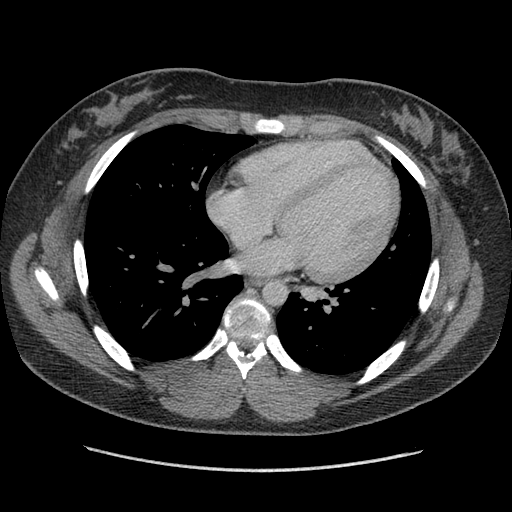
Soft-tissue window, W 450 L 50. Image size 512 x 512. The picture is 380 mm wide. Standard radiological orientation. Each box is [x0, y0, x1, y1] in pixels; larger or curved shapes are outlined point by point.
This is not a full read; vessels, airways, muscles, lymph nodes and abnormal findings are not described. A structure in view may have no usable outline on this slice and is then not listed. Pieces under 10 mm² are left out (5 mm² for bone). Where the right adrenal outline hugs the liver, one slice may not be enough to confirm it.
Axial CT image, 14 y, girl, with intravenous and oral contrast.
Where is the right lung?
Outline 177,124 204,132 250,136 254,140 248,147 228,157 212,173 203,194 205,213 225,239 227,255 210,265 199,261 199,268 184,277 180,288 184,291 203,280 220,280 234,275 241,278 243,286 227,302 213,334 198,349 181,357 156,361 131,353 109,329 90,288 84,234 92,195 114,159 137,138 with a hole 206,164 208,169 200,188 194,192 189,182 197,180 with a hole 158,256 176,270 168,274 155,269 with a hole 186,293 190,296 190,305 173,318 171,315 with a hole 202,295 210,299 207,302 194,299 with a hole 160,306 162,309 142,330 142,323.
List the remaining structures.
- Spinal canal: [237, 337, 255, 349]
- Left lung: outline 394,160 417,183 429,219 429,263 415,307 388,347 363,367 347,373 315,371 294,360 285,349 276,318 292,293 306,302 315,304 319,301 329,316 332,309 340,304 332,291 361,274 386,249 392,252 396,248 392,239 400,220 402,189 392,164
- Heart: outline 348,137 360,138 380,151 389,162 398,184 399,212 381,252 357,274 326,284 263,278 244,271 204,207 202,192 210,178 233,154 252,144 280,138
- Esophagus: [246, 277, 266, 286]
- Right breast: outline 172,69 213,74 219,81 220,90 209,99 165,107 131,121 92,149 62,177 55,178 47,172 39,155 43,139 72,108 116,84
- Left breast: outline 331,80 365,82 399,90 427,102 459,125 478,147 495,176 503,198 500,215 485,225 466,224 433,173 403,142 358,119 305,110 300,102 304,90 312,84
- Skeleton: outline 36,270 43,270 48,275 57,292 57,297 55,299 53,299 49,295 38,281 35,274; [74, 242, 87, 294]; outline 132,132 133,134 111,160 95,183 86,191 85,189 88,179 100,158 118,140; outline 96,327 98,327 108,334 125,351 132,366 131,369 125,368 120,365 105,350 94,331; outline 218,330 223,330 225,332 227,341 207,358 197,360 194,359 193,358 197,354 210,344; [224, 315, 230, 325]; outline 231,341 235,343 239,351 243,352 243,355 238,357 238,359 242,363 254,363 246,372 246,376 244,378 242,377 241,372 236,363 226,350 228,344; outline 248,300 252,300 260,304 268,314 268,319 265,317 265,314 254,305 246,303; [247, 342, 266, 360]; [253, 334, 257, 338]; [256, 120, 283, 132]; outline 270,335 274,335 277,337 283,350 299,367 297,371 294,371 283,366 271,352 266,344 266,339; outline 400,342 403,342 404,345 399,355 382,372 371,379 361,383 360,380 365,375 370,365 385,352; outline 378,137 384,139 401,150 416,165 423,176 425,182 424,185 421,184 405,166 379,141; outline 434,261 437,261 438,264 438,281 432,300 427,308 425,310 422,310 419,303 420,296 430,267
- Outer skin contour: outline 161,68 198,68 239,80 315,82 349,78 377,82 414,94 459,123 486,156 510,217 510,293 495,344 484,362 450,390 398,415 334,433 293,437 217,435 145,425 82,403 36,375 20,354 1,293 1,219 12,181 37,141 72,106 117,80